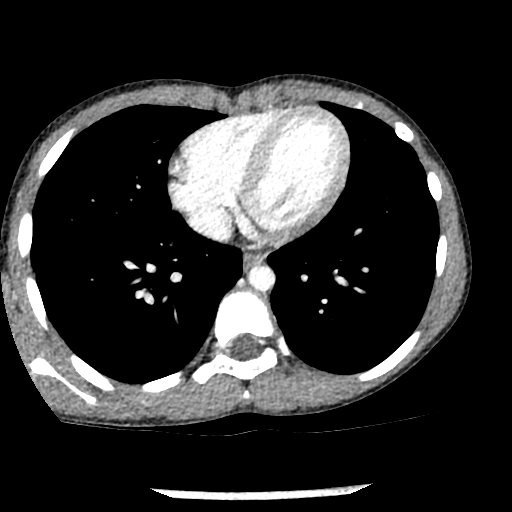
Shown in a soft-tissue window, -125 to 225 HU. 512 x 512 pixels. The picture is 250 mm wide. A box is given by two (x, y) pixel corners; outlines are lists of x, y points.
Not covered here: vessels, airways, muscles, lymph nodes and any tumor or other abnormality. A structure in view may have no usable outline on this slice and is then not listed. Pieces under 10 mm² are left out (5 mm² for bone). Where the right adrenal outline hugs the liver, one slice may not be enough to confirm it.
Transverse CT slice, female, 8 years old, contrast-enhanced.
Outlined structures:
[{"structure": "spinal canal", "location": ["outline (244, 334) (252, 335) (257, 339) (257, 352) (255, 356) (250, 359) (238, 360) (233, 358) (230, 354) (232, 343) (238, 336)"]},
{"structure": "right lung", "location": ["outline (133, 106) (192, 108) (221, 115) (188, 133) (174, 147) (165, 168) (165, 191) (170, 211) (178, 214) (193, 233) (233, 248) (241, 255) (241, 273) (217, 303) (211, 326) (193, 356) (176, 371) (148, 381) (122, 381) (85, 361) (66, 342) (48, 316) (32, 266) (34, 205) (44, 179) (66, 147) (81, 132) (103, 118) with a hole (128, 257) (142, 269) (127, 270) (121, 261) with a hole (147, 261) (158, 267) (155, 274) (144, 271) with a hole (176, 270) (184, 276) (178, 284) (173, 284) (168, 278) with a hole (139, 275) (144, 276) (140, 283) (126, 285) with a hole (151, 281) (156, 298) (153, 306) (133, 297) (136, 289) (148, 287)"], "area": "about 90.1 cm² on this slice"},
{"structure": "left lung", "location": ["outline (328, 102) (366, 112) (386, 124) (411, 148) (423, 169) (437, 212) (433, 280) (417, 324) (384, 359) (353, 373) (321, 369) (299, 357) (286, 341) (271, 300) (276, 271) (268, 257) (314, 229) (329, 214) (346, 188) (352, 161) (350, 136) (342, 120) (324, 106) with a hole (335, 267) (353, 285) (368, 293) (359, 294) (339, 286) (329, 276)"], "area": "about 66.1 cm² on this slice"},
{"structure": "heart", "location": ["outline (299, 105) (317, 106) (333, 114) (345, 129) (349, 141) (346, 178) (324, 217) (299, 235) (266, 249) (226, 243) (208, 237) (190, 225) (183, 213) (174, 207) (168, 183) (170, 161) (181, 143) (197, 130) (225, 118)"], "area": "about 48.3 cm² on this slice"},
{"structure": "esophagus", "location": ["(243, 250)-(265, 274)"]},
{"structure": "skeleton", "location": ["outline (27, 213) (31, 217) (31, 242) (27, 253) (22, 256) (17, 241) (18, 229) (21, 219)", "outline (28, 278) (31, 278) (35, 282) (39, 292) (45, 313) (44, 319) (46, 328) (38, 321) (27, 297) (26, 280)", "outline (38, 357) (43, 358) (57, 373) (71, 385) (95, 398) (95, 402) (93, 404) (88, 403) (65, 383) (51, 375) (33, 373) (29, 365) (33, 360)", "outline (70, 130) (73, 131) (61, 153) (50, 168) (44, 174) (40, 175) (39, 168) (46, 154) (52, 146)", "outline (72, 356) (79, 358) (94, 369) (104, 377) (113, 388) (110, 390) (104, 390) (82, 377) (76, 371) (72, 364)", "outline (176, 373) (179, 373) (179, 381) (174, 386) (159, 392) (149, 392) (143, 389) (143, 386) (149, 382)", "outline (267, 348) (271, 349) (275, 353) (276, 363) (250, 379) (238, 378) (228, 373) (218, 372) (211, 375) (203, 383) (196, 381) (193, 377) (193, 374) (201, 366) (209, 363) (220, 353) (231, 359) (244, 362) (259, 357)", "outline (237, 292) (250, 292) (263, 303) (268, 314) (272, 332) (270, 335) (265, 336) (258, 336) (249, 332) (239, 333) (228, 340) (222, 347) (217, 344) (218, 339) (215, 333) (218, 311) (223, 300)", "(279, 338)-(288, 354)", "outline (416, 332) (418, 332) (419, 334) (413, 347) (391, 369) (369, 380) (360, 379) (359, 377) (362, 374) (382, 363)", "(395, 122)-(413, 141)", "(428, 172)-(442, 200)", "(436, 236)-(447, 275)"]},
{"structure": "outer skin contour", "location": ["outline (280, 74) (326, 76) (366, 88) (404, 112) (429, 141) (453, 180) (469, 237) (470, 282) (457, 318) (442, 338) (397, 378) (361, 399) (327, 411) (283, 416) (244, 413) (190, 425) (147, 429) (95, 427) (63, 419) (50, 407) (34, 383) (1, 302) (1, 211) (29, 147) (58, 116) (116, 86) (154, 79) (192, 80) (229, 86)"]}]